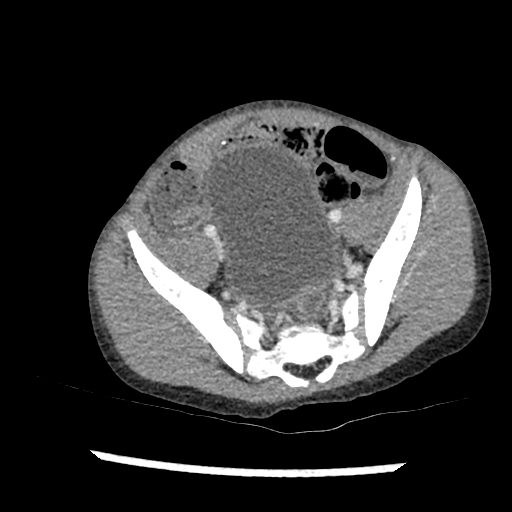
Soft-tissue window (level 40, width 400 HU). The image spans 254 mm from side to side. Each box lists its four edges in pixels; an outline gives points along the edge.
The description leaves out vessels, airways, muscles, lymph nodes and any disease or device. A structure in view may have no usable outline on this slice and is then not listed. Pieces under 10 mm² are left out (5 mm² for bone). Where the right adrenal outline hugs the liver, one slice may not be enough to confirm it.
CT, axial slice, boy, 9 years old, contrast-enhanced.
Structures:
| Label | Position |
|---|---|
| Small intestine | outline (249, 121) (325, 125) (327, 127) (321, 137) (322, 154) (310, 167) (302, 156) (271, 140) (244, 141) (220, 148) (205, 161) (200, 173) (200, 186) (210, 220) (190, 233) (172, 235) (161, 231) (152, 219) (149, 197) (167, 164) (183, 152) |
| Large intestine | left=295, top=288, right=326, bottom=317; outline (333, 125) (349, 126) (372, 140) (387, 157) (389, 175) (379, 187) (366, 187) (359, 199) (338, 207) (326, 207) (314, 186) (313, 169) (324, 154) (324, 134) |
| Urinary bladder | outline (252, 142) (278, 144) (304, 161) (333, 233) (339, 276) (327, 287) (306, 287) (292, 299) (248, 306) (238, 302) (230, 287) (222, 241) (204, 192) (203, 171) (210, 158) (218, 152) |
| Skeleton | outline (131, 230) (136, 232) (150, 252) (167, 268) (218, 303) (223, 320) (236, 334) (243, 352) (241, 373) (227, 364) (199, 330) (147, 280) (131, 247) (128, 237) (128, 232); outline (354, 292) (358, 297) (358, 322) (350, 331) (364, 349) (357, 357) (339, 363) (329, 379) (324, 382) (316, 379) (333, 361) (328, 354) (307, 363) (287, 361) (282, 364) (284, 372) (306, 381) (308, 383) (305, 386) (291, 386) (277, 375) (259, 378) (247, 370) (250, 357) (257, 350) (244, 343) (236, 319) (238, 314) (261, 325) (263, 330) (257, 340) (259, 348) (265, 352) (274, 350) (282, 339) (281, 333) (292, 327) (302, 330) (313, 327) (330, 337) (340, 339) (347, 332) (343, 306); outline (413, 177) (418, 181) (421, 191) (418, 229) (402, 264) (381, 331) (375, 342) (370, 345) (364, 327) (363, 298) (366, 291) (364, 279) (372, 258) (402, 206) |
| Outer skin contour | outline (259, 100) (294, 100) (325, 108) (361, 126) (425, 148) (460, 178) (481, 220) (491, 273) (485, 319) (466, 345) (416, 375) (376, 393) (348, 401) (307, 405) (255, 419) (211, 413) (146, 395) (126, 384) (113, 371) (98, 345) (88, 298) (90, 260) (103, 228) (146, 170) (182, 133) (218, 112) |